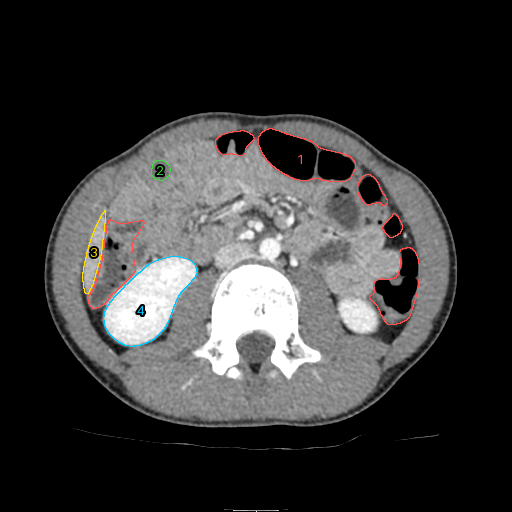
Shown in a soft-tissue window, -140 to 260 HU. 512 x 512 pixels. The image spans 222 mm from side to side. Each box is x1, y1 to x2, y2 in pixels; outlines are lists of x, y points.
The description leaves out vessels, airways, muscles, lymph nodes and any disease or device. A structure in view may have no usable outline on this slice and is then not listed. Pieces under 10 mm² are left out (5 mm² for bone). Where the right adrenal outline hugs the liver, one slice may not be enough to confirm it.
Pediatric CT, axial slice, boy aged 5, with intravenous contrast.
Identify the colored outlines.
1: large intestine
2: gallbladder
3: liver
4: right kidney
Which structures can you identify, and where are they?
Liver: outline [104, 210, 105, 223, 101, 255, 93, 284, 89, 292, 85, 293, 82, 281, 82, 272, 86, 252, 94, 228]; 1.9 cm²
Large intestine: outline [109, 219, 119, 223, 139, 220, 144, 222, 132, 243, 135, 271, 103, 305, 92, 308, 88, 303, 87, 296, 96, 281, 102, 260, 106, 225]; outline [240, 130, 247, 131, 254, 137, 254, 139, 246, 147, 245, 153, 243, 155, 231, 153, 221, 154, 216, 148, 215, 139, 221, 134]; outline [268, 128, 310, 140, 321, 148, 350, 156, 355, 162, 353, 174, 345, 181, 328, 181, 319, 178, 299, 180, 289, 177, 272, 166, 260, 150, 258, 136]; outline [365, 174, 370, 174, 378, 182, 382, 192, 387, 199, 387, 203, 385, 205, 382, 205, 379, 202, 367, 205, 362, 201, 358, 195, 357, 185, 362, 176]; outline [406, 247, 412, 248, 418, 258, 419, 279, 417, 293, 409, 317, 400, 323, 387, 324, 369, 296, 374, 291, 373, 283, 375, 280, 382, 278, 389, 279, 396, 276, 400, 266, 399, 251]; x1=382 y1=213 x2=402 y2=237; 19.1 cm²
Right kidney: outline [169, 256, 191, 260, 197, 273, 178, 296, 166, 326, 146, 343, 129, 346, 118, 342, 104, 326, 103, 316, 107, 305, 146, 265]; 9.6 cm²
Small intestine: outline [196, 139, 210, 140, 220, 156, 238, 157, 243, 157, 255, 141, 261, 157, 271, 168, 302, 183, 315, 180, 344, 183, 352, 178, 358, 167, 361, 168, 355, 184, 359, 200, 365, 206, 389, 206, 389, 214, 381, 222, 380, 230, 385, 246, 397, 251, 395, 274, 373, 278, 371, 290, 364, 297, 352, 294, 336, 296, 322, 275, 308, 267, 296, 253, 282, 249, 286, 230, 298, 225, 296, 214, 301, 210, 309, 218, 315, 218, 318, 213, 295, 194, 281, 190, 266, 193, 264, 199, 271, 206, 277, 206, 275, 213, 284, 219, 283, 229, 279, 229, 261, 209, 253, 207, 241, 215, 245, 228, 233, 240, 224, 243, 208, 265, 201, 266, 189, 257, 177, 254, 151, 254, 138, 269, 134, 241, 146, 222, 144, 219, 115, 220, 109, 213, 110, 203, 147, 162, 150, 162, 149, 174, 154, 180, 167, 180, 172, 167, 162, 154] with a hole [240, 191, 248, 195, 242, 210, 224, 217, 221, 224, 202, 226, 196, 234, 184, 231, 187, 216, 201, 194, 207, 205, 213, 205]; 40.1 cm²
Gallbladder: x1=151 y1=160 x2=170 y2=180
Left kidney: outline [345, 297, 359, 297, 373, 306, 379, 316, 379, 327, 375, 332, 370, 334, 361, 334, 349, 328, 342, 321, 337, 311, 337, 304, 340, 299]; 2.3 cm²
Bones: outline [248, 264, 272, 268, 287, 279, 297, 305, 298, 335, 304, 344, 320, 354, 315, 362, 301, 363, 289, 378, 271, 361, 274, 338, 260, 329, 243, 333, 235, 342, 239, 360, 232, 366, 240, 373, 238, 377, 228, 376, 227, 370, 221, 375, 216, 373, 207, 358, 194, 353, 210, 338, 217, 284, 232, 270]
Skin surface: outline [205, 112, 253, 116, 309, 115, 340, 124, 414, 174, 432, 193, 447, 220, 455, 247, 456, 281, 451, 309, 440, 333, 384, 395, 347, 419, 318, 426, 259, 427, 196, 427, 156, 419, 129, 406, 95, 379, 69, 349, 53, 321, 45, 291, 45, 258, 54, 222, 70, 193, 92, 170, 150, 132, 176, 119]